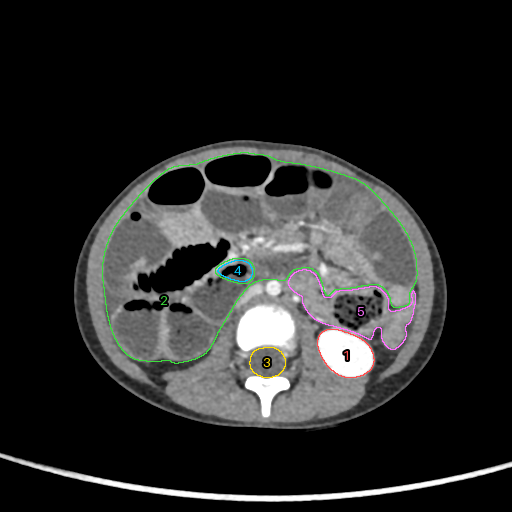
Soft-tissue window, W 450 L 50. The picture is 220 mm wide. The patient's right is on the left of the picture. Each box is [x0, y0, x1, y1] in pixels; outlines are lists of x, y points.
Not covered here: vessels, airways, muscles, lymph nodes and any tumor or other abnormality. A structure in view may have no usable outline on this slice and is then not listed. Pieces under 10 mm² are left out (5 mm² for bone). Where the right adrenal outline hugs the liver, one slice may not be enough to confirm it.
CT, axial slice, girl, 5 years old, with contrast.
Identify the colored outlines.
1: left kidney
2: small intestine
3: spinal canal
4: duodenum
5: large intestine
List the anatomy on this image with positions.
[{"structure": "spinal canal", "location": ["outline 263,347 274,347 281,351 283,354 285,358 285,366 278,375 272,377 262,377 254,373 250,368 249,361 252,352 258,348"]},
{"structure": "duodenum", "location": ["outline 234,260 243,260 250,264 252,268 252,274 249,279 245,281 238,281 225,277 217,271 218,268 222,265"]},
{"structure": "small intestine", "location": ["outline 240,152 263,154 285,162 331,170 367,185 397,218 413,246 417,275 409,293 409,303 393,307 387,292 377,284 335,289 326,295 318,274 311,268 302,267 294,269 285,280 263,279 251,284 236,301 203,355 178,363 130,357 118,345 110,328 102,280 104,251 114,226 138,195 168,168 with a hole 233,258 244,258 252,264 254,275 247,283 228,280 215,272 220,264"]},
{"structure": "large intestine", "location": ["outline 302,269 310,270 316,275 325,297 330,297 339,290 376,286 386,294 391,311 408,306 412,301 413,290 415,304 411,320 405,327 406,336 403,342 395,349 390,349 382,341 379,327 374,330 371,339 368,339 314,319 305,309 302,297 288,285 290,276"]},
{"structure": "left kidney", "location": ["outline 326,329 342,330 364,340 373,353 374,361 371,369 363,375 356,377 344,377 331,370 322,359 317,346 319,334"]},
{"structure": "bones", "location": ["outline 259,305 271,305 276,309 281,308 289,314 294,325 293,335 288,342 290,345 289,348 266,344 244,351 239,346 237,342 237,329 240,319 248,310", "outline 250,376 259,376 263,378 281,376 286,378 289,382 289,387 287,389 278,391 271,399 270,412 269,415 266,417 262,415 260,397 253,390 248,389 245,386 245,382"]},
{"structure": "skin surface", "location": ["outline 228,144 288,144 331,154 387,184 411,206 425,225 436,246 445,277 446,308 442,330 431,356 418,374 379,407 346,423 309,431 211,427 160,409 131,393 115,381 89,351 76,318 74,280 80,252 95,222 110,203 138,178 192,151"]}]